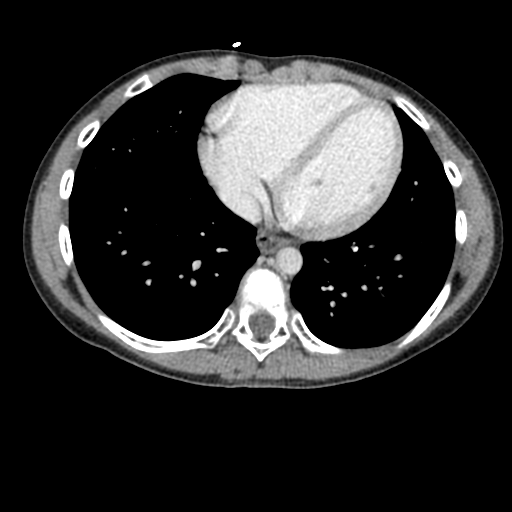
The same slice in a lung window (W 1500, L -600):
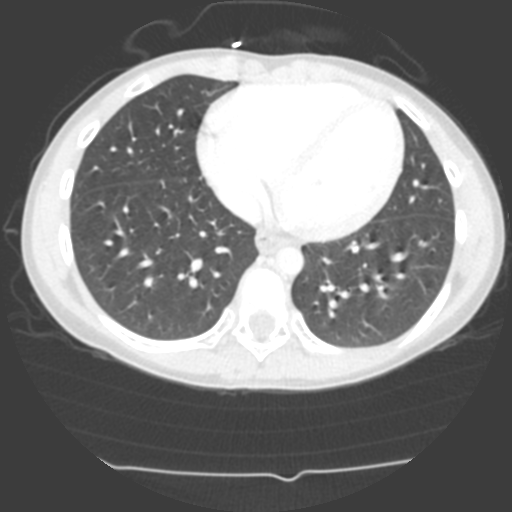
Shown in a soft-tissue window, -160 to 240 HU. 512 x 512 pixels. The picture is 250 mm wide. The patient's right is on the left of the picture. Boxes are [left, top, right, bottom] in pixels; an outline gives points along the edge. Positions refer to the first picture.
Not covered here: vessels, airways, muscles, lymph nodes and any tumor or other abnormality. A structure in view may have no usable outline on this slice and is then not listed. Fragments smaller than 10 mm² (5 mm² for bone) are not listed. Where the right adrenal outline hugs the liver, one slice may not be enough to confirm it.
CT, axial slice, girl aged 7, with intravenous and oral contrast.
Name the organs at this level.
Spinal canal, right lung, left lung, heart and esophagus.
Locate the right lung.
Outline 178,73 239,82 235,89 218,99 208,110 197,140 197,156 204,176 222,203 256,229 259,255 241,278 232,302 212,327 193,337 161,340 127,329 94,302 74,263 68,202 80,156 102,124 127,100.
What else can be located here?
- Spinal canal: [250, 312, 274, 335]
- Left lung: outline 397,108 426,135 451,186 455,209 453,257 441,289 410,329 381,345 339,347 322,340 309,329 292,303 290,288 304,262 300,250 303,244 334,240 355,231 380,209 390,195 402,169 404,152 402,129 395,112
- Heart: outline 306,82 346,84 380,98 391,108 401,137 399,169 383,201 356,227 328,238 303,238 241,218 218,198 202,168 198,148 206,116 223,96 245,85
- Esophagus: [256, 233, 281, 251]
- Skeleton: [58, 225, 72, 263]; [59, 170, 73, 198]; [78, 121, 98, 146]; outline 227,309 232,312 233,320 231,325 215,343 207,348 194,348 171,352 147,352 136,349 110,331 101,320 102,317 107,318 126,330 149,340 169,342 186,340 204,334 220,320; [126, 75, 151, 95]; outline 258,269 262,269 278,279 281,284 284,295 283,308 287,314 285,324 289,333 289,336 281,345 270,351 261,360 242,344 233,333 239,323 240,311 247,305 253,310 248,316 248,326 252,333 250,339 260,344 268,343 271,340 270,334 276,326 276,318 259,302 255,303 244,298 243,290 247,283 246,280 253,271; outline 295,314 300,315 308,330 315,337 322,342 334,347 337,351 334,353 324,353 318,351 311,351 305,347 298,335 293,330 292,319; outline 394,94 396,94 400,98 404,99 411,104 423,116 429,125 428,127 425,128 417,123 393,99 392,96; outline 446,285 449,286 449,292 441,309 436,316 421,333 410,341 403,343 431,307; [444, 161, 462, 185]; [456, 211, 467, 242]
- Outer skin contour: outline 197,50 235,50 270,56 318,55 351,60 397,78 447,116 472,146 493,184 503,229 502,253 495,277 476,310 457,330 406,361 356,381 309,389 244,388 198,385 152,373 80,339 56,319 32,283 22,244 26,202 44,155 68,120 105,86 145,63